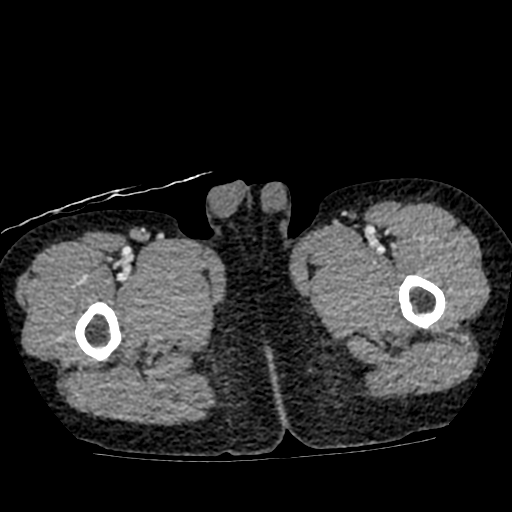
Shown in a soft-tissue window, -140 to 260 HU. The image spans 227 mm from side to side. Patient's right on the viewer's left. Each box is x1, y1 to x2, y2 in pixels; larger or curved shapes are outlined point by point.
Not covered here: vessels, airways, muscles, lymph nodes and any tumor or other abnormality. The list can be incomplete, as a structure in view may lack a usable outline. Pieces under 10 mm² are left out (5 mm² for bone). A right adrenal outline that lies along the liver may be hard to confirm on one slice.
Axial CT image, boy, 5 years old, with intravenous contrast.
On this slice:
[{"structure": "gonads (testes)", "location": ["x1=208 y1=179 x2=246 y2=218", "x1=261 y1=182 x2=288 y2=213"]},
{"structure": "bones", "location": ["x1=74 y1=302 x2=121 y2=360", "x1=398 y1=275 x2=445 y2=328"]},
{"structure": "skin surface", "location": ["outline [236, 178, 286, 183, 291, 192, 292, 213, 298, 222, 307, 220, 330, 194, 353, 184, 396, 178, 433, 180, 470, 196, 510, 234, 510, 302, 483, 371, 464, 402, 445, 423, 394, 441, 359, 447, 321, 449, 286, 442, 256, 455, 186, 457, 127, 453, 99, 447, 76, 435, 60, 419, 28, 371, 1, 303, 1, 254, 42, 217, 71, 209, 130, 207, 152, 210, 170, 217, 190, 232, 199, 232, 206, 222, 204, 200, 209, 188, 214, 184, 219, 186, 233, 182]"]}]